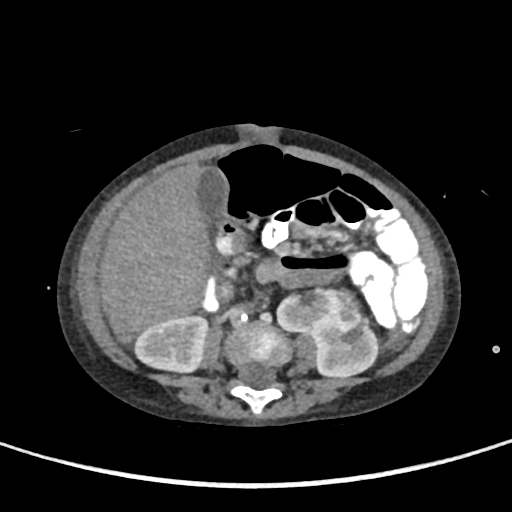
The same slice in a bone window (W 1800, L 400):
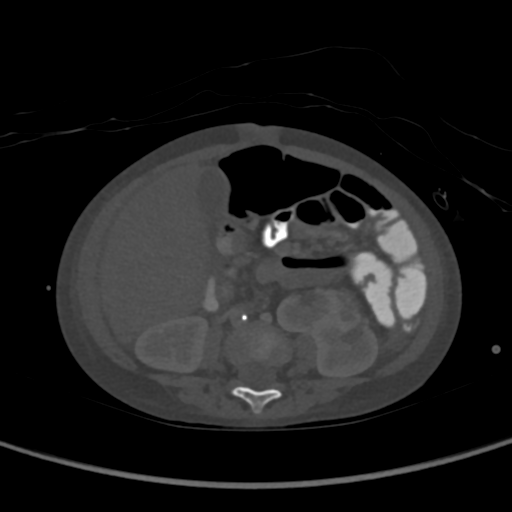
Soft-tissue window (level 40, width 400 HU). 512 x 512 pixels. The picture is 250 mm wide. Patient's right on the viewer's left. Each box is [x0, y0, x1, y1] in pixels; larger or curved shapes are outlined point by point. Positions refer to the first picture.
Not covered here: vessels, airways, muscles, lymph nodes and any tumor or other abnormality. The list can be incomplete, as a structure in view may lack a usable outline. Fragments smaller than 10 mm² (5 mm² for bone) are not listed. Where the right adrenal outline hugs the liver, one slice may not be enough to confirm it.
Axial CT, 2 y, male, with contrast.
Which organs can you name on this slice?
Liver, right kidney, gallbladder, large intestine, small intestine and left kidney.
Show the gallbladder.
At [194, 168, 225, 221].
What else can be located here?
- Liver: outline 190,164 199,168 191,198 207,232 210,254 198,306 192,313 153,323 128,343 122,343 110,326 101,288 102,265 110,233 130,198 170,170
- Right kidney: outline 188,316 200,317 207,324 201,360 194,370 180,372 160,369 148,365 137,356 135,345 145,330 163,322
- Large intestine: outline 253,143 272,144 338,168 341,171 339,182 323,194 302,199 258,221 255,236 244,254 245,263 237,276 233,302 223,311 209,314 202,310 201,300 227,202 226,181 214,162 232,150; outline 336,253 349,254 350,262 339,281 331,285 287,289 282,287 276,280 260,283 255,278 255,267 260,260 282,255 320,257; [383, 330, 409, 351]
- Small intestine: outline 345,172 358,174 383,191 408,223 419,245 428,287 421,319 411,336 400,329 382,326 350,280 353,252 370,250 389,261 374,241 371,219 345,241 292,238 272,249 264,247 261,242 263,226 273,214 336,189
- Left kidney: outline 320,288 348,293 361,314 361,322 373,332 377,354 366,369 340,377 322,375 316,366 317,346 314,338 307,332 288,331 280,325 277,308 284,298 299,294 304,303 310,304 314,291
- Bones: outline 240,385 246,386 256,391 274,388 279,390 281,395 277,398 268,401 263,405 260,411 256,413 244,399 234,395 231,392 235,387
- Skin surface: outline 230,124 292,128 344,144 392,174 435,217 449,241 457,264 460,307 455,332 445,354 416,389 392,403 351,417 277,429 229,429 166,419 137,409 105,390 76,360 60,326 56,281 64,247 80,215 109,182 147,154 193,132